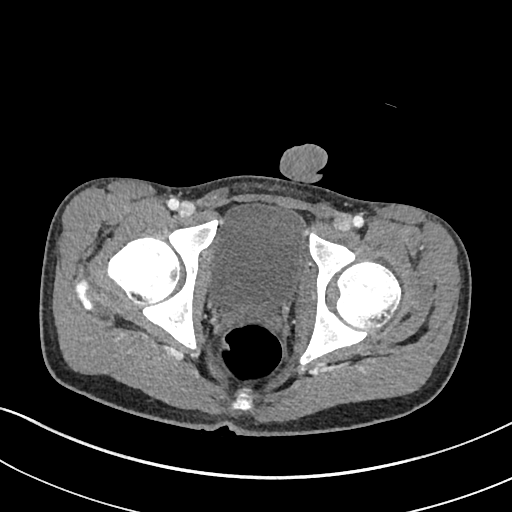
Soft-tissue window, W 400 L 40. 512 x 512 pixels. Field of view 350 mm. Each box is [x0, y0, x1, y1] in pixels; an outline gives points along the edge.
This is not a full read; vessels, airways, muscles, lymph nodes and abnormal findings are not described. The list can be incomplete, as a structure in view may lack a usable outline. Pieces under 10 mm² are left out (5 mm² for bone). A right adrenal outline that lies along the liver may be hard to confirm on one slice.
CT, axial slice, boy, 16 years old, contrast given.
Outlined structures:
Urinary bladder: outline 248,203 286,208 305,221 297,284 290,300 282,306 224,306 213,302 208,295 210,271 224,214 233,206
Rectum: outline 244,321 258,321 270,327 281,338 284,348 284,359 279,369 267,379 252,384 240,383 231,379 217,356 223,332
Right femoral head: outline 82,279 84,279 88,284 88,288 85,291 85,295 91,305 91,308 89,310 87,310 83,306 74,289 75,285; outline 142,237 156,238 167,244 176,255 179,266 179,275 173,290 161,300 149,304 135,303 130,300 123,288 108,275 110,259 125,245
Left femoral head: outline 361,262 374,262 388,269 396,278 401,292 393,315 385,323 375,328 356,327 343,319 336,309 336,301 340,294 337,284 340,275 346,269
Other bones: outline 212,220 217,221 213,239 197,257 197,272 191,300 195,346 191,348 148,319 143,310 146,305 175,295 185,283 186,269 181,257 168,244 170,234 181,228 197,226; [237, 400, 248, 408]; outline 311,234 344,246 354,255 353,260 338,270 327,283 325,304 341,322 367,331 365,336 356,343 334,349 302,363 300,359 312,337 318,305 317,279 319,269 310,253
Outer skin contour: outline 302,145 322,150 325,162 321,181 330,190 371,203 404,204 430,212 446,222 463,244 471,273 467,330 449,379 430,401 406,415 355,431 253,439 225,429 190,431 134,417 64,387 51,375 40,343 42,263 54,214 74,189 100,178 134,178 166,186 195,186 232,176 271,176 277,172 284,154